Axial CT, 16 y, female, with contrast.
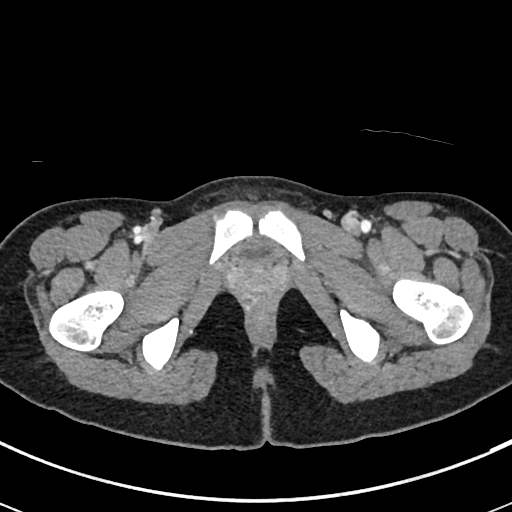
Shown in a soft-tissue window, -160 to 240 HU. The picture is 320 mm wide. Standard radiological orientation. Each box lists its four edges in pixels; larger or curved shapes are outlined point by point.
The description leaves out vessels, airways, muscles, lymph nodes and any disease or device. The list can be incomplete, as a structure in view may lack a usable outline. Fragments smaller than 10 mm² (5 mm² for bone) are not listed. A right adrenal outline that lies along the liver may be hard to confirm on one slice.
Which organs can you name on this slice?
Right proximal femur, urinary bladder and left proximal femur.
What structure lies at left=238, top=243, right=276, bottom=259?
Urinary bladder.
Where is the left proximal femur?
Outline (400, 278) (440, 284) (462, 296) (473, 313) (471, 325) (466, 333) (452, 343) (444, 345) (432, 343) (423, 324) (401, 311) (394, 303) (392, 286); about 13.8 cm² on this slice.
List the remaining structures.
- Right proximal femur: outline (100, 290) (114, 290) (120, 293) (124, 306) (120, 315) (104, 330) (99, 345) (91, 351) (79, 351) (58, 342) (49, 331) (49, 322) (54, 311) (81, 296); about 12.4 cm² on this slice
- Other bones: left=142, top=318, right=178, bottom=369; outline (230, 210) (240, 211) (251, 219) (251, 234) (232, 244) (217, 259) (210, 263) (210, 258) (215, 241) (217, 224) (216, 223) (219, 220) (223, 219); outline (271, 211) (281, 212) (295, 226) (300, 235) (301, 247) (304, 255) (304, 258) (302, 260) (281, 243) (268, 235) (260, 232) (259, 221); outline (341, 310) (346, 311) (356, 319) (360, 319) (368, 323) (379, 336) (377, 353) (370, 361) (364, 361) (358, 357) (350, 348) (340, 316)
- Outer skin contour: outline (232, 176) (280, 177) (346, 196) (441, 192) (467, 198) (488, 210) (511, 230) (510, 387) (455, 415) (386, 437) (307, 449) (265, 445) (245, 450) (210, 451) (161, 445) (84, 425) (38, 407) (1, 386) (1, 238) (34, 212) (59, 202) (106, 197) (165, 200) (207, 182)